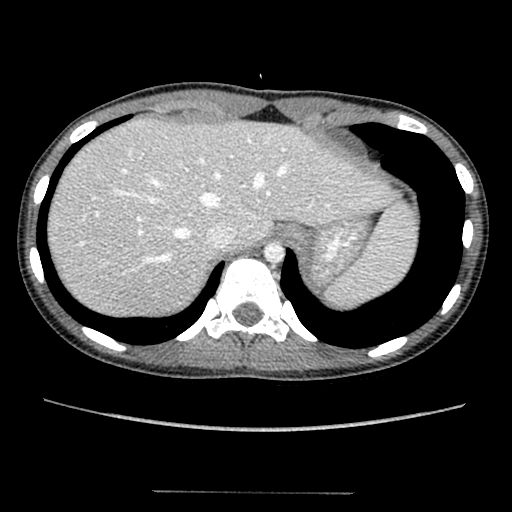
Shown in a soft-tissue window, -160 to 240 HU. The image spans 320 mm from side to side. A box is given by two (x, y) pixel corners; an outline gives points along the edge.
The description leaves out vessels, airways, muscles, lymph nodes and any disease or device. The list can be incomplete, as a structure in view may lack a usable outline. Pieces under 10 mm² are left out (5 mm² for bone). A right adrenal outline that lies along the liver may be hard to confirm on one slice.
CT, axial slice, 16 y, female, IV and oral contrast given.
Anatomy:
Vertebral canal: (234, 302)-(261, 325). Right lung at outline (83, 140) (85, 141) (63, 166) (47, 206) (45, 243) (55, 275) (69, 297) (90, 312) (106, 318) (158, 320) (176, 316) (187, 310) (208, 285) (215, 268) (220, 266) (217, 286) (205, 302) (199, 316) (188, 327) (168, 339) (154, 343) (129, 343) (86, 325) (60, 304) (46, 280) (38, 250) (40, 207) (64, 155); outline (109, 124) (109, 126) (101, 130) (97, 134) (89, 136) (100, 127). Left lung at outline (359, 124) (382, 124) (420, 134) (430, 140) (449, 161) (463, 191) (463, 224) (457, 272) (435, 312) (402, 335) (372, 345) (345, 347) (321, 339) (300, 320) (282, 288) (286, 253) (292, 252) (301, 283) (320, 305) (332, 312) (348, 314) (402, 284) (414, 266) (422, 237) (418, 192) (383, 165) (386, 151) (373, 147) (352, 130). The heart is at (322, 128)-(367, 163). Esophagus: (279, 223)-(301, 239). Liver: outline (139, 118) (176, 124) (241, 120) (289, 125) (387, 184) (397, 197) (379, 209) (319, 226) (280, 219) (263, 241) (216, 254) (199, 290) (178, 311) (156, 316) (108, 315) (80, 302) (65, 286) (50, 249) (48, 217) (60, 178) (78, 151) (105, 131). Spleen: outline (399, 201) (408, 204) (416, 220) (414, 249) (402, 276) (387, 290) (358, 303) (332, 304) (325, 300) (324, 290) (359, 258) (384, 212). Stomach at outline (358, 216) (367, 216) (370, 219) (370, 230) (363, 248) (352, 262) (325, 285) (318, 288) (311, 281) (307, 271) (307, 257) (313, 233) (323, 226). The bone is at (29, 248)-(43, 281); (34, 175)-(48, 203); outline (90, 121) (94, 121) (96, 123) (93, 129) (78, 140) (72, 142) (70, 140) (72, 132) (82, 124); outline (84, 327) (95, 330) (111, 338) (125, 348) (122, 350) (114, 350) (94, 341) (83, 332) (82, 328); outline (242, 258) (253, 259) (265, 265) (276, 285) (280, 303) (290, 303) (297, 319) (314, 336) (315, 341) (304, 339) (290, 327) (282, 341) (277, 341) (266, 333) (241, 330) (226, 330) (216, 338) (208, 334) (205, 326) (187, 340) (177, 339) (199, 319) (208, 302) (216, 299) (228, 267) with a hole (246, 300) (255, 302) (264, 312) (263, 317) (248, 328) (239, 324) (232, 315) (232, 310); outline (401, 337) (404, 337) (406, 341) (402, 346) (396, 350) (382, 354) (380, 356) (369, 355) (368, 353) (370, 351) (380, 345); (398, 115)-(426, 132); outline (456, 285) (460, 287) (459, 294) (451, 307) (446, 312) (442, 313) (444, 301) (452, 288); (456, 164)-(473, 193); (462, 220)-(473, 247). Body surface (skin): outline (177, 82) (217, 82) (247, 88) (323, 90) (367, 96) (402, 104) (435, 122) (462, 148) (473, 164) (483, 186) (489, 216) (487, 252) (481, 277) (457, 322) (430, 348) (405, 363) (374, 373) (315, 381) (147, 377) (104, 365) (63, 339) (36, 308) (20, 272) (18, 218) (28, 177) (53, 141) (83, 114) (126, 94).